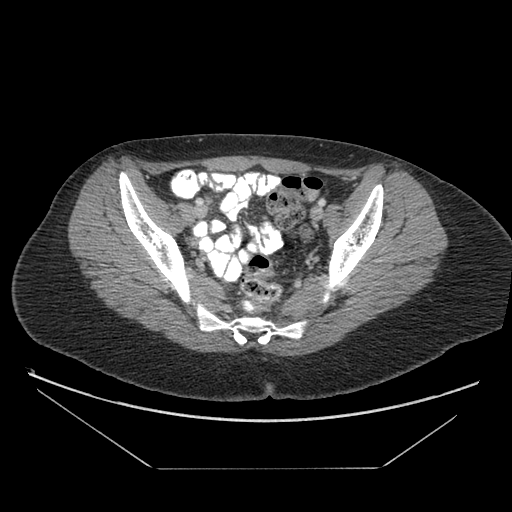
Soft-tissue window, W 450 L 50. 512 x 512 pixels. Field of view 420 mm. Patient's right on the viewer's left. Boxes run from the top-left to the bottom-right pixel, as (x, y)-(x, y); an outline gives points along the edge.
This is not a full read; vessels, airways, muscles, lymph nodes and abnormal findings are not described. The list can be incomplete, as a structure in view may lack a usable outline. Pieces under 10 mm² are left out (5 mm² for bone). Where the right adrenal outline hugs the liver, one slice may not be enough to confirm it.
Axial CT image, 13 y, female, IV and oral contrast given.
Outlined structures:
- Large intestine: (169, 169)-(199, 198); (237, 253)-(282, 315); (266, 175)-(323, 241)
- Small intestine: outline (265, 216) (272, 221) (280, 233) (283, 245) (268, 254) (264, 252) (251, 253) (243, 263) (237, 279) (233, 282) (218, 277) (210, 266) (205, 253) (199, 247) (192, 230) (193, 226) (203, 220) (216, 219) (224, 223) (227, 230) (233, 224) (240, 225) (245, 237) (249, 232) (244, 222) (258, 226); outline (200, 171) (226, 172) (232, 174) (251, 171) (276, 175) (281, 179) (267, 194) (261, 196) (252, 195) (249, 198) (247, 206) (242, 207) (237, 212) (235, 220) (231, 220) (220, 210) (220, 204) (230, 190) (226, 189) (218, 192) (207, 185) (202, 186) (198, 176) (198, 172)
- Bones: outline (122, 173) (127, 176) (150, 219) (174, 239) (183, 259) (183, 267) (189, 287) (187, 301) (182, 299) (171, 282) (164, 278) (145, 248) (131, 231) (122, 207) (119, 183); outline (198, 306) (201, 306) (219, 320) (228, 324) (238, 318) (259, 318) (270, 322) (276, 328) (284, 328) (291, 324) (302, 322) (302, 331) (299, 337) (291, 337) (273, 333) (266, 343) (260, 343) (258, 339) (265, 335) (267, 331) (265, 329) (260, 329) (254, 326) (248, 326) (244, 329) (237, 329) (239, 333) (245, 338) (243, 343) (239, 343) (234, 338) (233, 331) (228, 327) (212, 330) (201, 329) (200, 319) (198, 316); outline (378, 185) (383, 189) (383, 200) (380, 224) (373, 242) (347, 275) (345, 282) (342, 285) (330, 285) (329, 266) (334, 243) (353, 223) (370, 193)
- Skin surface: outline (219, 133) (283, 134) (357, 144) (414, 164) (465, 192) (510, 235) (510, 289) (499, 326) (491, 333) (456, 345) (398, 377) (359, 391) (322, 399) (204, 401) (173, 397) (106, 375) (35, 341) (14, 312) (12, 275) (22, 249) (66, 179) (90, 157) (121, 142)